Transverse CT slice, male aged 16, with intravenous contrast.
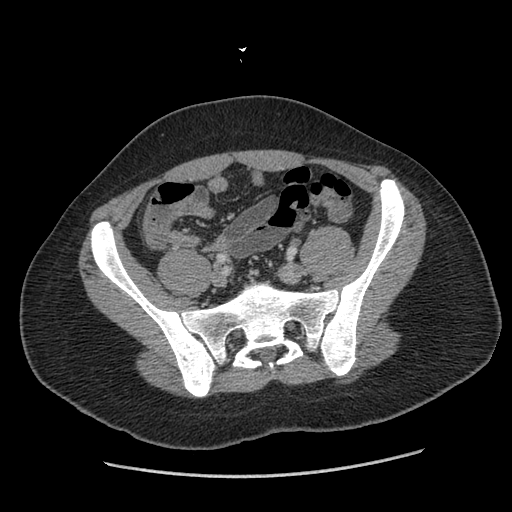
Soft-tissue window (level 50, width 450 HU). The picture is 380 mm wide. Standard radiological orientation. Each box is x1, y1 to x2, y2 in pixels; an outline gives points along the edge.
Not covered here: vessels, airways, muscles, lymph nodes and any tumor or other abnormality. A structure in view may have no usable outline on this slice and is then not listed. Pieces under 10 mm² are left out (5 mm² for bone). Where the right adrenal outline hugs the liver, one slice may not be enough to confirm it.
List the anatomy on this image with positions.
The large intestine is at outline [163, 181, 203, 184, 207, 188, 213, 215, 205, 217, 185, 214, 176, 218, 170, 226, 171, 229, 190, 236, 192, 240, 168, 249, 155, 251, 147, 245, 142, 236, 141, 219, 151, 192]; outline [304, 163, 332, 170, 351, 185, 351, 218, 333, 223, 328, 218, 326, 207, 321, 205, 307, 209, 302, 213, 297, 228, 273, 245, 244, 257, 234, 256, 224, 235, 225, 228, 251, 205, 272, 196, 278, 190, 285, 171]. Small intestine at x1=207 y1=177 x2=225 y2=194; x1=249 y1=172 x2=267 y2=192. Bones: outline [384, 180, 395, 183, 403, 204, 403, 218, 394, 242, 363, 295, 355, 326, 354, 361, 342, 375, 336, 374, 326, 362, 321, 339, 310, 346, 300, 322, 289, 319, 282, 326, 283, 338, 299, 347, 299, 356, 286, 363, 278, 363, 289, 351, 285, 344, 278, 343, 247, 352, 249, 359, 259, 362, 255, 367, 235, 365, 236, 355, 248, 344, 248, 339, 242, 329, 234, 329, 223, 341, 225, 356, 222, 359, 212, 357, 209, 389, 204, 395, 195, 395, 184, 384, 176, 356, 163, 330, 101, 270, 94, 258, 92, 230, 100, 222, 106, 222, 111, 228, 121, 264, 143, 296, 158, 309, 179, 315, 215, 308, 252, 286, 265, 285, 282, 292, 306, 294, 335, 290, 339, 294, 364, 272, 372, 257, 382, 219, 380, 190] with a hole [334, 310, 334, 317, 324, 327, 323, 318] with a hole [192, 332, 202, 336, 211, 352, 210, 355, 204, 346, 192, 336]. The skin surface is at outline [260, 95, 288, 98, 313, 106, 402, 152, 425, 168, 459, 205, 475, 233, 500, 310, 499, 332, 489, 358, 477, 372, 435, 399, 389, 421, 321, 433, 283, 431, 220, 449, 199, 451, 144, 443, 79, 411, 34, 375, 20, 337, 19, 310, 24, 279, 35, 254, 68, 206, 140, 131, 166, 114, 186, 106].